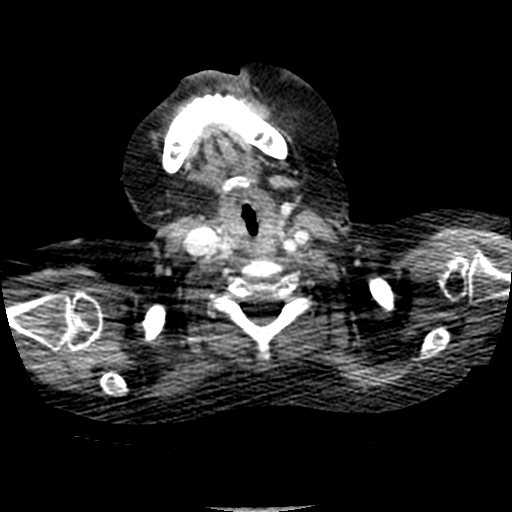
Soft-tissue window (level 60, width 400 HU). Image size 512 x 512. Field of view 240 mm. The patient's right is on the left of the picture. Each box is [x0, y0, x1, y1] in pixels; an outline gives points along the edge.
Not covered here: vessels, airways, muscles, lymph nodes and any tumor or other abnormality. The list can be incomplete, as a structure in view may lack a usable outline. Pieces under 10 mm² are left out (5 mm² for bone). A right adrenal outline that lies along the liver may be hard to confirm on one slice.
Axial CT, boy aged 4, IV contrast given.
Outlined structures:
| Organ or tissue | Where |
|---|---|
| Spinal canal | outline 253,294 270,294 276,298 279,302 277,313 273,317 265,320 258,320 252,318 245,309 245,302 |
| Esophagus | [250, 240, 276, 257] |
| Bones | outline 78,292 92,299 101,314 99,335 84,348 74,350 69,347 64,351 54,349 45,342 18,331 9,321 8,308 47,295; [100, 372, 126, 395]; outline 154,306 158,306 163,310 164,321 161,330 158,334 154,338 148,339 146,337 144,320 146,318 148,311; outline 216,94 242,100 261,114 263,120 283,138 286,146 285,156 277,158 269,155 257,146 246,143 238,134 212,123 203,128 207,134 194,142 193,151 184,158 181,165 175,171 168,171 163,164 163,153 171,123 182,108 196,98; outline 250,262 270,262 280,268 283,273 294,275 294,280 300,289 299,296 309,297 313,302 271,337 267,343 269,356 265,359 260,355 258,342 233,319 228,311 210,305 212,301 210,295 221,296 226,292 with a hole 245,296 256,300 283,299 286,304 274,321 259,327 243,314 235,302; [224, 176, 248, 190]; outline 377,279 383,280 389,287 391,292 391,307 389,309 387,309 379,303 372,295 370,285 374,280; outline 439,328 447,333 447,342 444,347 438,350 434,355 423,356 422,347 426,336 432,331; outline 477,251 496,270 509,276 509,286 505,296 487,299 478,304 469,303 464,299 447,300 442,294 443,288 440,281 449,269 448,264 458,256 461,256 470,264 475,258 |
| Skin surface | outline 251,63 272,64 294,73 325,101 337,125 338,160 349,201 361,219 379,222 438,208 468,208 510,220 510,303 491,352 479,366 449,389 419,403 386,412 344,413 268,406 176,423 125,425 89,419 56,407 43,396 32,379 1,304 1,253 28,250 73,238 121,237 135,233 139,224 124,191 122,163 127,144 138,124 186,77 203,71 232,70 |